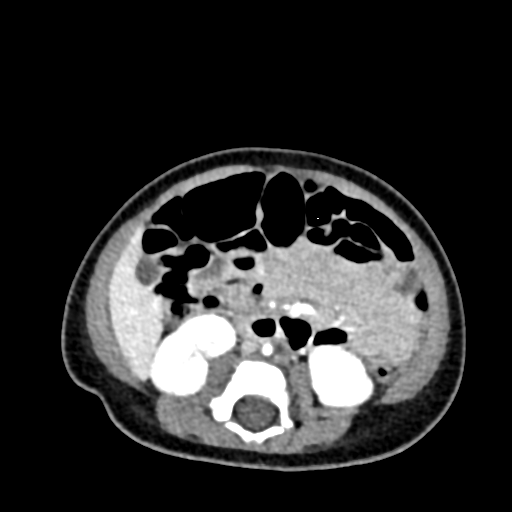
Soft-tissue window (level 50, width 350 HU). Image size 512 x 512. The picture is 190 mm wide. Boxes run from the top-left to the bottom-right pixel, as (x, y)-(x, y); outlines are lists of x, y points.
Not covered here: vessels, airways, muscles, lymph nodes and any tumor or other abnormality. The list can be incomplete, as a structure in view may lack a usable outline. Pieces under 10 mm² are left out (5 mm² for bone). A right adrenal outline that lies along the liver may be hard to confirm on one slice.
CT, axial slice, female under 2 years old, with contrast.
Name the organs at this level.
Liver, gallbladder, duodenum, small intestine, large intestine, right kidney and left kidney.
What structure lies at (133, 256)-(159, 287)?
Gallbladder.
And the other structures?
- Liver: outline (138, 227) (138, 253) (131, 267) (131, 276) (138, 285) (155, 297) (162, 318) (161, 334) (149, 359) (148, 375) (144, 380) (138, 380) (133, 376) (122, 357) (112, 327) (108, 301) (113, 270)
- Duodenum: (234, 311)-(278, 342)
- Small intestine: outline (321, 181) (380, 210) (403, 231) (415, 250) (421, 283) (413, 294) (412, 302) (427, 317) (427, 328) (412, 362) (398, 376) (389, 365) (379, 361) (367, 364) (354, 350) (338, 343) (316, 345) (303, 356) (284, 352) (277, 342) (280, 316) (299, 318) (316, 315) (317, 310) (309, 302) (269, 300) (266, 309) (245, 309) (229, 319) (222, 314) (225, 298) (195, 284) (196, 276) (212, 263) (209, 244) (235, 238) (256, 228) (270, 247) (290, 248) (306, 226) (306, 196) (316, 192)
- Large intestine: outline (255, 170) (282, 170) (294, 176) (300, 185) (307, 178) (316, 180) (318, 187) (315, 191) (303, 192) (304, 224) (300, 234) (288, 247) (272, 246) (256, 226) (221, 241) (204, 242) (211, 255) (210, 262) (195, 274) (193, 285) (199, 290) (219, 295) (223, 300) (221, 308) (217, 312) (201, 312) (186, 317) (163, 335) (162, 304) (150, 289) (161, 277) (161, 269) (154, 258) (140, 253) (144, 220) (166, 200) (181, 195) (185, 190); (369, 363)-(393, 385); (414, 288)-(428, 313)
- Right kidney: outline (202, 314) (215, 314) (225, 319) (235, 330) (235, 341) (227, 351) (207, 360) (207, 378) (198, 392) (188, 396) (168, 394) (152, 381) (152, 358) (160, 343) (179, 325)
- Left kidney: outline (324, 345) (344, 348) (360, 359) (372, 383) (372, 392) (364, 402) (348, 407) (330, 407) (321, 402) (310, 375) (308, 355) (313, 349)
- Skeleton: outline (243, 361) (257, 361) (274, 366) (281, 372) (285, 382) (287, 417) (292, 424) (288, 428) (285, 427) (281, 433) (268, 436) (260, 442) (253, 439) (246, 441) (225, 425) (227, 422) (232, 422) (253, 434) (274, 426) (280, 426) (282, 424) (280, 408) (268, 397) (260, 394) (242, 395) (234, 402) (229, 418) (221, 421) (214, 417) (210, 405) (214, 398) (219, 397) (224, 392) (237, 367)
- Outer skin contour: outline (230, 148) (303, 150) (358, 166) (394, 188) (435, 234) (447, 255) (461, 294) (465, 316) (465, 361) (459, 387) (445, 414) (428, 433) (406, 449) (371, 463) (317, 471) (266, 471) (174, 457) (126, 435) (70, 376) (60, 344) (62, 314) (76, 269) (96, 235) (133, 194) (164, 172) (198, 156)